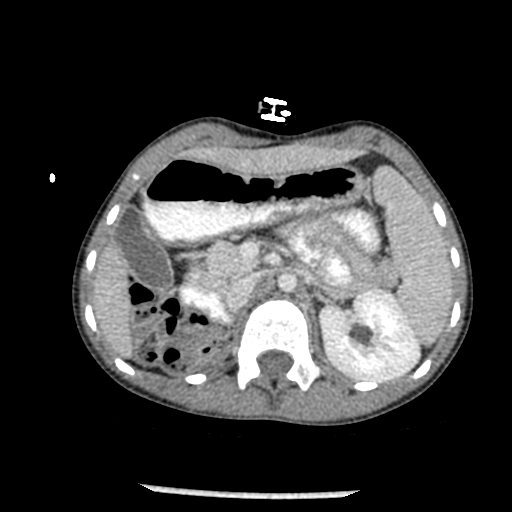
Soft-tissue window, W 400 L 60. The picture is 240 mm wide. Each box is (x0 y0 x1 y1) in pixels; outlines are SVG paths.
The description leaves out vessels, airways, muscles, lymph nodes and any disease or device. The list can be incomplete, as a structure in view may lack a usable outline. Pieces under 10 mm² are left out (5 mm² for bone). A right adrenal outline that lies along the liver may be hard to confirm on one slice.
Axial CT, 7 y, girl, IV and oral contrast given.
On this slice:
| Organ or tissue | Where |
|---|---|
| Spinal canal | (258 349 293 377) |
| Liver | outline M110 240L125 268L128 281L129 357L117 354L108 345L98 325L92 303L94 275L102 252Z; outline M290 145L331 150L363 149L333 163L269 173L242 171L200 157L180 153L199 147L267 148Z |
| Gallbladder | outline M128 204H132L139 210L151 234L163 246L173 272L174 280L171 287L160 288L148 285L139 280L126 265L112 237V229L118 215Z |
| Spleen | outline M380 165L395 170L417 192L431 212L447 251L451 274L449 314L439 337L428 346L418 339L396 293L401 276L386 230V208L373 194L374 173Z |
| Stomach | outline M174 158L199 160L234 172L264 177L349 165L363 175L364 188L359 198L350 203L309 209L265 227L219 235L196 243L166 244L149 226L142 209L140 189L153 171Z |
| Pancreas | (206 240 253 287); (377 258 398 287) |
| Duodenum | outline M197 263L203 267L202 281L204 284L211 289L225 291L224 305L231 316V321L229 323L213 321L207 315L187 307L181 300V284L185 276Z |
| Small intestine | outline M352 207L364 210L376 221L380 230V248L375 261L374 284L342 299L308 280L298 270L294 254L273 230L296 218Z |
| Large intestine | outline M130 275L152 290L176 297L189 311L235 331L231 357L223 372L193 371L176 375L137 364L133 352Z |
| Left kidney | outline M373 289L385 290L395 298L420 351L417 362L408 371L385 381L356 379L337 369L326 356L319 317L321 310L328 306L351 310L356 298Z |
| Bones | (85 305 96 330); (86 250 96 270); (106 205 119 224); (115 358 134 375); (186 374 205 384); outline M271 300L291 302L303 314L306 321L309 353L319 372L305 390L286 376L294 363L292 355L276 348L260 352L255 359L259 374L250 379L242 389L238 384L240 368L238 349L246 323L258 306Z; (354 381 377 391); (412 360 430 378); (433 203 446 226); (450 247 459 267); (450 302 460 326) |
| Skin surface | outline M202 117H219L289 132L363 120L389 129L415 152L442 190L459 222L469 253L473 285L471 317L463 341L447 367L427 389L377 417L350 425L316 427L185 413L129 391L100 367L80 336L72 305L73 273L83 238L102 202L131 160L168 129Z |